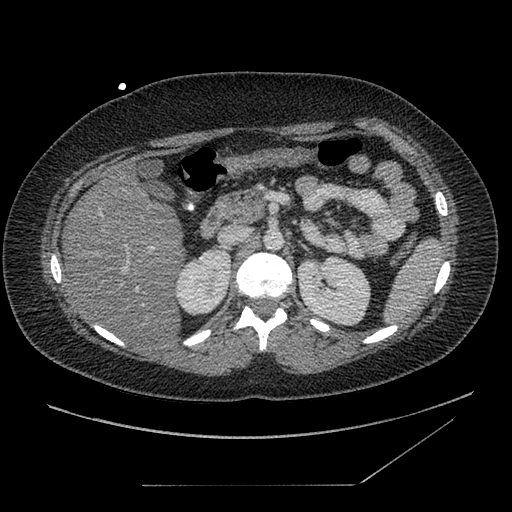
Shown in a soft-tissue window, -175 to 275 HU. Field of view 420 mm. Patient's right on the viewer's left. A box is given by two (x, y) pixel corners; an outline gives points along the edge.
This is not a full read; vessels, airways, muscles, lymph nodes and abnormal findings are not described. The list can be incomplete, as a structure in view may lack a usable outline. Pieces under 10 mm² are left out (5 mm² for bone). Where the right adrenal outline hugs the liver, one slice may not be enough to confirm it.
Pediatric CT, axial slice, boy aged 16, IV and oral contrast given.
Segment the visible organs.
Spinal canal at (253, 298)-(275, 318). Liver: outline (131, 163) (136, 165) (139, 187) (151, 201) (171, 208) (182, 229) (184, 259) (172, 286) (180, 315) (180, 331) (172, 342) (159, 347) (135, 348) (87, 315) (72, 291) (63, 260) (64, 227) (73, 207) (95, 184). Gallbladder at outline (160, 159) (163, 160) (163, 169) (157, 179) (170, 187) (173, 191) (174, 195) (173, 198) (170, 200) (163, 200) (150, 194) (145, 186) (146, 180) (140, 173) (138, 168) (141, 162). Spleen: outline (429, 236) (437, 239) (441, 249) (441, 260) (433, 285) (425, 300) (414, 313) (402, 321) (388, 324) (385, 321) (385, 311) (392, 284) (401, 267) (418, 244). Duodenum at outline (238, 189) (254, 189) (262, 194) (258, 197) (240, 203) (233, 208) (222, 219) (218, 229) (211, 237) (206, 237) (202, 235) (200, 232) (200, 226) (213, 205) (224, 194). Small intestine at outline (365, 158) (373, 163) (389, 159) (400, 165) (402, 178) (412, 185) (418, 219) (410, 223) (402, 235) (388, 242) (389, 252) (383, 257) (352, 257) (322, 252) (302, 234) (299, 226) (302, 216) (334, 233) (363, 232) (369, 227) (370, 220) (361, 210) (343, 201) (327, 203) (316, 212) (308, 210) (301, 201) (295, 182) (307, 175) (319, 183) (367, 187) (387, 200) (388, 189) (374, 176) (356, 168). Large intestine: outline (340, 136) (363, 138) (369, 147) (344, 164) (330, 169) (314, 164) (255, 169) (224, 180) (205, 195) (195, 209) (183, 203) (185, 194) (176, 181) (176, 165) (186, 152) (210, 140) (217, 141) (225, 153) (234, 153) (266, 147) (311, 146) (320, 140); outline (412, 230) (414, 230) (416, 234) (415, 242) (412, 248) (399, 265) (391, 265) (391, 258) (398, 251) (404, 239). The right kidney is at outline (213, 248) (222, 250) (229, 255) (230, 273) (227, 289) (223, 298) (213, 310) (200, 315) (191, 314) (185, 311) (179, 303) (176, 294) (177, 282) (184, 266) (189, 261) (198, 257) (204, 251). The left kidney is at outline (333, 256) (356, 265) (369, 283) (370, 296) (365, 314) (352, 325) (334, 323) (314, 313) (306, 306) (300, 294) (298, 266) (307, 260) (319, 264). Bones: (50, 257)-(61, 280); outline (98, 326) (115, 336) (120, 343) (111, 341) (101, 335) (96, 330) (96, 327); outline (205, 330) (207, 330) (209, 334) (202, 341) (192, 345) (186, 344) (186, 340); (236, 253)-(291, 297); outline (245, 308) (249, 308) (256, 317) (264, 322) (271, 319) (278, 309) (283, 310) (285, 313) (285, 320) (269, 332) (265, 346) (263, 348) (260, 347) (258, 334) (252, 326) (249, 325) (244, 327) (237, 327) (237, 323); (311, 320)-(327, 331); outline (389, 326) (395, 327) (395, 330) (390, 335) (377, 341) (366, 342) (366, 339) (369, 336); outline (445, 263) (449, 266) (449, 273) (443, 285) (438, 290) (436, 290) (436, 280) (441, 267); (436, 193)-(447, 214). Skin surface at outline (240, 71) (315, 72) (371, 82) (394, 92) (419, 109) (439, 125) (468, 157) (487, 190) (493, 208) (497, 228) (497, 265) (481, 315) (458, 345) (442, 359) (396, 381) (345, 395) (285, 402) (247, 398) (228, 403) (189, 403) (134, 395) (101, 385) (59, 366) (26, 338) (16, 321) (2, 280) (1, 239) (18, 190) (38, 159) (76, 121) (125, 91) (175, 76).